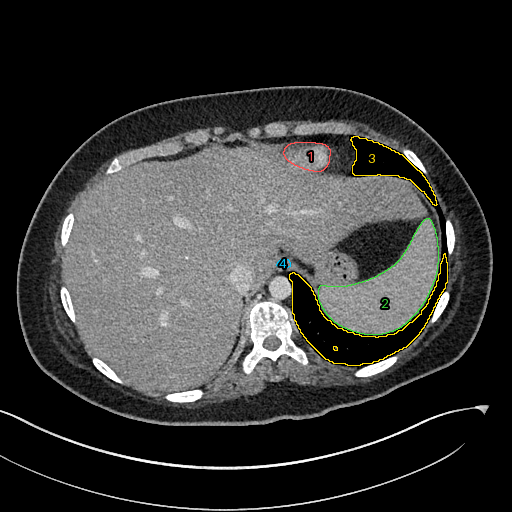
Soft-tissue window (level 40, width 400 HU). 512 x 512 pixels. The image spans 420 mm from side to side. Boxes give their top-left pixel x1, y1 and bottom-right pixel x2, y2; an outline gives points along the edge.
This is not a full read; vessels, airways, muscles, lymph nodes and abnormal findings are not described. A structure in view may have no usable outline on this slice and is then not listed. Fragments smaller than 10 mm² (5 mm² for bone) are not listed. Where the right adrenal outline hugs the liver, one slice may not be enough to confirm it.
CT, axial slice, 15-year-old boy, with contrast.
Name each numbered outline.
1: heart
2: spleen
3: left lung
4: esophagus
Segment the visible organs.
Liver: outline [242, 146, 273, 150, 292, 166, 305, 171, 360, 177, 388, 176, 404, 180, 416, 191, 425, 206, 425, 213, 416, 218, 384, 219, 360, 225, 315, 262, 308, 262, 283, 248, 262, 280, 255, 279, 250, 265, 235, 262, 229, 269, 228, 280, 232, 289, 241, 296, 241, 315, 237, 335, 223, 365, 195, 388, 162, 392, 135, 386, 120, 377, 89, 348, 65, 283, 64, 262, 80, 202, 99, 180, 136, 164, 174, 161, 206, 147]
Spinal canal: x1=262 y1=336 x2=281 y2=351
Esophagus: x1=276 y1=258 x2=290 y2=268
Heart: x1=283 y1=142 x2=330 y2=171
Left lung: outline [444, 253, 447, 282, 427, 322, 406, 347, 383, 359, 360, 365, 333, 363, 306, 340, 294, 320, 292, 282, 289, 279, 292, 272, 311, 287, 319, 309, 338, 328, 362, 336, 393, 334, 420, 314, 428, 302, 438, 279]; outline [353, 136, 378, 142, 402, 154, 425, 177, 435, 195, 437, 204, 432, 204, 424, 192, 409, 179, 397, 175, 354, 175, 352, 173, 352, 165, 356, 159, 356, 150, 350, 140]
Stomach: x1=313 y1=249 x2=358 y2=285
Spleen: outline [426, 218, 431, 220, 435, 229, 438, 263, 433, 284, 418, 311, 401, 327, 382, 334, 359, 333, 334, 322, 319, 302, 319, 286, 346, 286, 383, 272, 401, 257]
Bones: outline [63, 288, 67, 290, 70, 296, 74, 312, 74, 320, 72, 320, 68, 315, 62, 303, 60, 293]; x1=61 y1=214 x2=73 y2=244; outline [95, 358, 101, 360, 112, 370, 120, 381, 115, 381, 100, 371, 93, 362]; x1=167 y1=390 x2=201 y2=402; outline [264, 302, 276, 303, 287, 313, 286, 320, 291, 326, 289, 338, 294, 345, 305, 354, 307, 360, 305, 364, 283, 353, 274, 360, 263, 356, 257, 361, 249, 373, 245, 371, 244, 361, 254, 346, 251, 338, 250, 312, 256, 304] with a hole [271, 334, 277, 335, 282, 342, 275, 351, 270, 351, 262, 347, 263, 339]; outline [393, 357, 396, 359, 395, 361, 390, 366, 377, 373, 367, 376, 356, 375, 358, 371, 367, 366, 376, 364]; outline [407, 150, 412, 152, 416, 156, 420, 161, 424, 171, 407, 157, 405, 153, 405, 151]; outline [446, 292, 448, 294, 447, 303, 438, 317, 434, 321, 432, 321, 438, 302, 441, 296]; x1=446 y1=221 x2=454 y2=252
Skin surface: outline [277, 86, 328, 86, 380, 100, 419, 125, 449, 156, 481, 208, 491, 241, 493, 264, 489, 296, 470, 345, 446, 367, 375, 399, 308, 419, 281, 419, 259, 425, 159, 425, 118, 415, 66, 389, 45, 373, 32, 357, 20, 325, 16, 299, 22, 245, 38, 204, 55, 175, 87, 139, 130, 112, 190, 96]